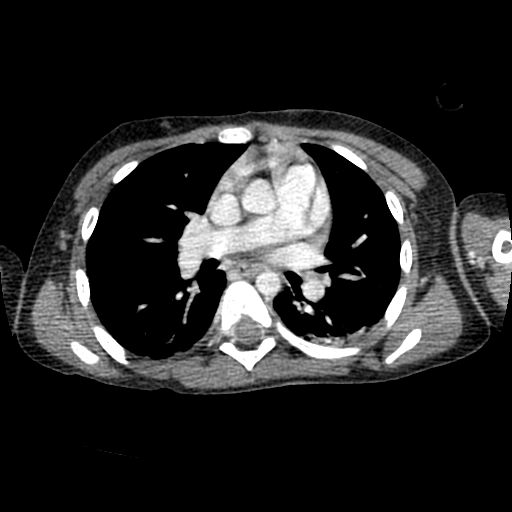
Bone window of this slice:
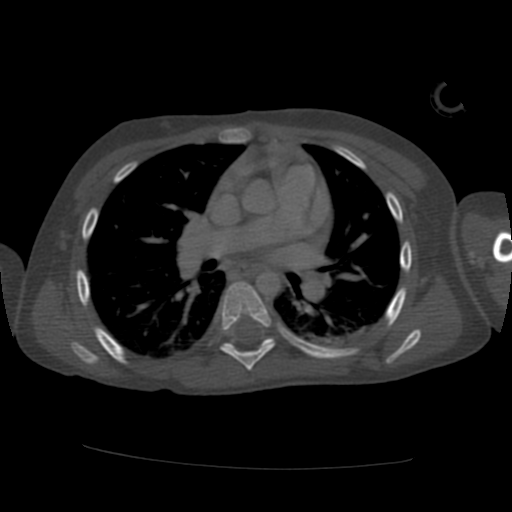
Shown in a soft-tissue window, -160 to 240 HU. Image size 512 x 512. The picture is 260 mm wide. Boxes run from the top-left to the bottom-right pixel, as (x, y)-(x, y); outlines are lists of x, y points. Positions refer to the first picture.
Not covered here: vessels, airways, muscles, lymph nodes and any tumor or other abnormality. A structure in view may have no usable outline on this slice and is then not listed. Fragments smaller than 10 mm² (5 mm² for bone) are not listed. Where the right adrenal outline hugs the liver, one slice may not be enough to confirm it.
Axial CT, girl aged 5, with intravenous contrast.
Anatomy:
The spinal canal is at outline (241, 319) (250, 319) (258, 327) (259, 339) (256, 342) (246, 344) (241, 343) (236, 339) (234, 327) (237, 322). The right lung is at outline (187, 144) (241, 144) (244, 149) (219, 176) (201, 212) (182, 210) (187, 220) (175, 242) (175, 264) (179, 277) (186, 284) (171, 301) (183, 300) (183, 310) (178, 326) (161, 344) (168, 347) (167, 354) (155, 357) (129, 349) (100, 318) (92, 300) (87, 250) (102, 207) (116, 186) (143, 162) with a hole (152, 234) (167, 241) (164, 244) (147, 244) (141, 240) with a hole (146, 301) (149, 305) (144, 310) (128, 315) (138, 303); outline (208, 260) (214, 260) (216, 262) (213, 270) (219, 270) (224, 274) (225, 283) (219, 295) (213, 315) (205, 330) (197, 339) (191, 339) (188, 347) (182, 349) (176, 346) (176, 336) (178, 331) (188, 323) (190, 308) (196, 297) (202, 291) (198, 282) (198, 277) (202, 272) (202, 265). Left lung: outline (306, 144) (331, 150) (368, 176) (381, 192) (399, 238) (399, 277) (383, 313) (376, 321) (355, 329) (343, 326) (343, 332) (339, 334) (329, 329) (317, 335) (303, 327) (294, 331) (274, 307) (274, 301) (287, 292) (299, 315) (314, 317) (319, 313) (315, 306) (326, 296) (334, 281) (330, 272) (324, 269) (334, 263) (326, 254) (334, 225) (332, 197) (320, 166) (304, 148) with a hole (363, 232) (368, 238) (353, 250) (351, 243) with a hole (354, 265) (364, 271) (366, 279) (349, 282) (335, 277) (342, 271) (352, 272) with a hole (321, 309) (332, 318) (332, 328) (325, 322). The esophagus is at (236, 263)-(252, 273). Bones: (71, 342)-(98, 363); (75, 270)-(89, 305); (81, 208)-(97, 239); outline (97, 327) (101, 328) (106, 332) (121, 347) (123, 350) (122, 354) (125, 363) (115, 359) (101, 345) (94, 331) (94, 329); (113, 162)-(136, 182); outline (233, 128) (243, 128) (248, 130) (252, 136) (245, 142) (221, 141) (219, 138) (220, 132) (225, 129); outline (235, 282) (245, 282) (256, 291) (266, 307) (267, 314) (271, 320) (268, 326) (263, 325) (253, 319) (246, 312) (243, 312) (240, 314) (240, 317) (229, 327) (227, 332) (221, 328) (222, 319) (219, 310) (221, 309) (221, 304) (226, 291); outline (268, 337) (273, 338) (274, 345) (256, 361) (249, 370) (241, 362) (220, 349) (220, 347) (224, 343) (231, 343) (240, 352) (254, 351); outline (278, 323) (290, 333) (306, 342) (325, 347) (339, 349) (355, 349) (356, 351) (348, 355) (333, 358) (320, 358) (312, 356) (291, 343) (284, 337) (278, 329); (334, 146)-(365, 168); (386, 192)-(402, 222); outline (402, 287) (405, 288) (405, 299) (398, 316) (394, 322) (389, 326) (386, 317) (386, 310) (398, 290); outline (415, 329) (418, 329) (421, 333) (419, 340) (412, 347) (401, 353) (392, 361) (389, 363) (386, 362) (386, 359) (402, 344) (408, 334); (400, 241)-(412, 271); outline (502, 230) (507, 231) (510, 236) (511, 256) (510, 261) (506, 264) (497, 261) (492, 253) (492, 245) (494, 240) (497, 234). The skin surface is at outline (290, 108) (331, 110) (382, 126) (416, 146) (459, 194) (494, 194) (510, 209) (510, 304) (499, 324) (478, 349) (456, 361) (389, 381) (288, 385) (221, 395) (109, 385) (56, 371) (27, 354) (20, 346) (1, 302) (1, 246) (20, 254) (32, 246) (66, 177) (95, 142) (121, 124) (144, 118) (200, 117).